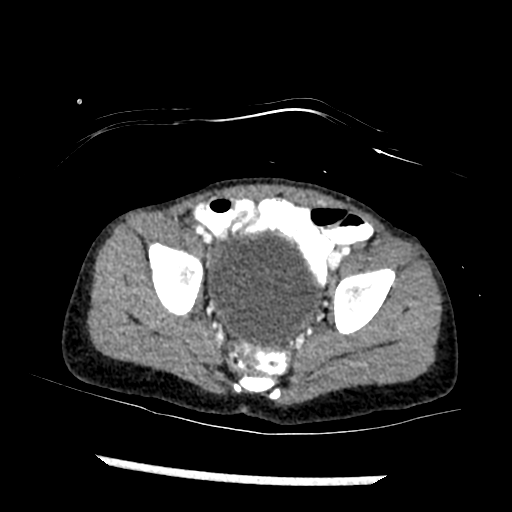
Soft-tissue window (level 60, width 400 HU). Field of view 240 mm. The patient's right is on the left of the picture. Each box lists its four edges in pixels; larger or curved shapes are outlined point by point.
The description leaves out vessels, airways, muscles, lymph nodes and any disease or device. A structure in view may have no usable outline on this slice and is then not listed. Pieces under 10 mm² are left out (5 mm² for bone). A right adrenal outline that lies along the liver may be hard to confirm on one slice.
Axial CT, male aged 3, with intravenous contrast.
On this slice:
Small intestine: outline (213, 195) (253, 200) (281, 196) (305, 206) (346, 207) (368, 221) (373, 227) (373, 234) (366, 241) (337, 244) (332, 248) (326, 260) (326, 284) (323, 287) (315, 269) (293, 237) (270, 228) (248, 232) (220, 225) (206, 208) (206, 201)
Large intestine: outline (200, 201) (203, 202) (204, 209) (210, 218) (218, 226) (229, 231) (227, 236) (221, 241) (219, 241) (204, 225) (193, 217) (191, 209) (195, 204)
Urinary bladder: outline (261, 231) (279, 232) (294, 242) (317, 276) (321, 292) (319, 309) (312, 322) (296, 337) (275, 348) (250, 345) (231, 334) (216, 314) (208, 291) (208, 263) (217, 246) (232, 233)
Rectum: left=226, top=338, right=290, bottom=376
Bones: outline (155, 243) (191, 255) (202, 267) (202, 278) (197, 296) (190, 310) (185, 314) (178, 315) (169, 311) (162, 304) (155, 291) (149, 259) (149, 247); left=234, top=376, right=274, bottom=391; left=272, top=390, right=278, bottom=397; outline (386, 268) (394, 273) (394, 280) (379, 309) (359, 329) (348, 334) (341, 333) (336, 327) (333, 313) (334, 294) (340, 284) (347, 278)
Skin surface: outline (246, 177) (286, 178) (327, 188) (375, 212) (424, 247) (445, 284) (456, 327) (457, 372) (444, 395) (408, 409) (328, 423) (281, 426) (249, 417) (199, 413) (162, 401) (109, 391) (81, 381) (70, 371) (62, 352) (64, 317) (83, 261) (103, 229) (131, 210) (212, 184)